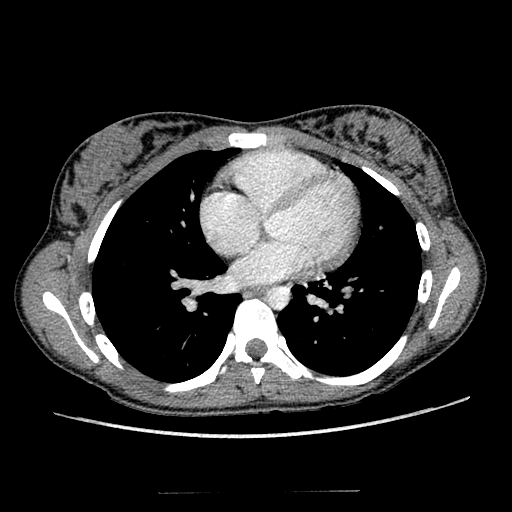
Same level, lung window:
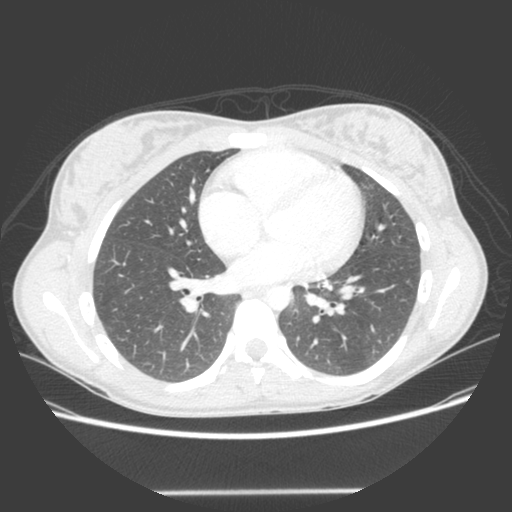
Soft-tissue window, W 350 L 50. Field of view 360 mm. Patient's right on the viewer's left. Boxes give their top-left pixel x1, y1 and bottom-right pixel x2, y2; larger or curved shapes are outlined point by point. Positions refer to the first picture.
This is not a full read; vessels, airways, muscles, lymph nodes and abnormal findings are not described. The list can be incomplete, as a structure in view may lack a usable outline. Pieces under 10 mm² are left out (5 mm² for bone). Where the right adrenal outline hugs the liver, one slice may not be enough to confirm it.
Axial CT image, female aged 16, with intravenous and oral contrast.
Structures:
- Right breast: outline [158, 112, 194, 114, 229, 123, 194, 133, 163, 152, 112, 190, 82, 224, 48, 228, 56, 181, 75, 149, 110, 124]; about 42.6 cm² on this slice
- Right lung: outline [202, 151, 225, 152, 228, 155, 210, 173, 201, 190, 196, 192, 191, 188, 188, 195, 189, 201, 197, 207, 197, 221, 203, 240, 224, 268, 213, 275, 187, 277, 171, 267, 168, 270, 171, 278, 169, 287, 180, 294, 179, 302, 190, 314, 208, 315, 202, 304, 206, 294, 223, 298, 229, 305, 230, 323, 220, 349, 206, 367, 189, 377, 169, 380, 143, 371, 113, 343, 94, 301, 94, 269, 106, 233, 128, 200, 176, 160]; about 99.4 cm² on this slice
- Heart: outline [274, 147, 303, 150, 329, 160, 352, 182, 361, 203, 359, 234, 347, 257, 330, 271, 289, 284, 254, 282, 237, 275, 209, 245, 199, 215, 202, 190, 220, 164, 242, 152]; about 88.4 cm² on this slice
- Spinal canal: outline [256, 338, 261, 339, 265, 343, 268, 348, 268, 351, 260, 356, 254, 357, 246, 352, 246, 345, 249, 341]
- Esophagus: x1=254 y1=285 x2=265 y2=294
- Left breast: outline [340, 105, 374, 105, 389, 109, 406, 118, 429, 139, 441, 157, 453, 194, 455, 214, 450, 221, 435, 221, 409, 184, 396, 173, 278, 120]; about 40.7 cm² on this slice
- Left lung: outline [345, 166, 360, 170, 384, 188, 410, 218, 419, 246, 419, 280, 413, 307, 394, 343, 367, 367, 353, 373, 333, 374, 307, 365, 293, 353, 280, 328, 279, 317, 300, 296, 317, 309, 312, 317, 315, 323, 325, 314, 343, 314, 344, 301, 363, 291, 355, 284, 358, 277, 350, 276, 337, 291, 339, 300, 327, 297, 334, 287, 330, 278, 358, 246, 365, 221, 362, 192, 344, 170]; about 69.8 cm² on this slice
- Skeleton: outline [45, 292, 51, 293, 59, 300, 79, 338, 84, 345, 98, 357, 98, 360, 96, 362, 94, 362, 79, 345, 65, 318, 59, 313, 50, 310, 44, 304, 43, 295]; outline [84, 293, 88, 293, 93, 301, 94, 315, 93, 322, 91, 324, 89, 324, 83, 318, 79, 307, 79, 299, 81, 295]; outline [117, 202, 120, 203, 105, 230, 95, 257, 90, 261, 88, 259, 88, 251, 91, 241, 102, 220, 109, 210]; outline [98, 335, 103, 335, 109, 340, 117, 353, 117, 360, 121, 367, 118, 367, 112, 363, 98, 347, 96, 342, 96, 336]; outline [251, 299, 259, 300, 270, 309, 276, 333, 285, 340, 291, 355, 310, 375, 292, 378, 274, 363, 261, 361, 268, 349, 262, 339, 254, 337, 246, 343, 244, 348, 251, 358, 250, 362, 237, 361, 234, 347, 219, 366, 213, 381, 189, 390, 170, 391, 168, 388, 171, 385, 195, 378, 212, 366, 221, 354, 228, 336, 236, 334, 234, 331, 236, 311, 244, 301]; outline [234, 133, 264, 134, 266, 137, 265, 144, 261, 144, 256, 147, 240, 147, 231, 145, 228, 137]; x1=251 y1=367 x2=264 y2=383; outline [403, 337, 405, 337, 405, 343, 396, 359, 382, 372, 369, 381, 356, 385, 333, 385, 321, 380, 350, 377, 367, 370, 379, 361]; outline [363, 167, 367, 167, 385, 178, 396, 187, 398, 192, 396, 194, 391, 192, 367, 173, 363, 169]; outline [418, 223, 421, 223, 428, 232, 430, 245, 427, 249, 424, 249, 420, 244, 416, 230, 416, 225]; outline [428, 270, 432, 276, 432, 284, 428, 298, 423, 302, 418, 298, 418, 289, 422, 275]; outline [455, 267, 458, 269, 460, 273, 458, 284, 444, 300, 439, 316, 434, 326, 431, 328, 429, 327, 429, 325, 436, 312, 439, 297, 450, 272]
- Outer skin contour: outline [342, 104, 388, 108, 410, 120, 427, 136, 445, 164, 457, 206, 479, 245, 486, 271, 483, 296, 468, 327, 445, 351, 392, 388, 350, 405, 287, 413, 179, 417, 147, 413, 123, 405, 56, 366, 38, 348, 16, 311, 16, 279, 46, 227, 52, 192, 60, 170, 84, 140, 114, 122, 148, 112, 191, 112, 259, 122]